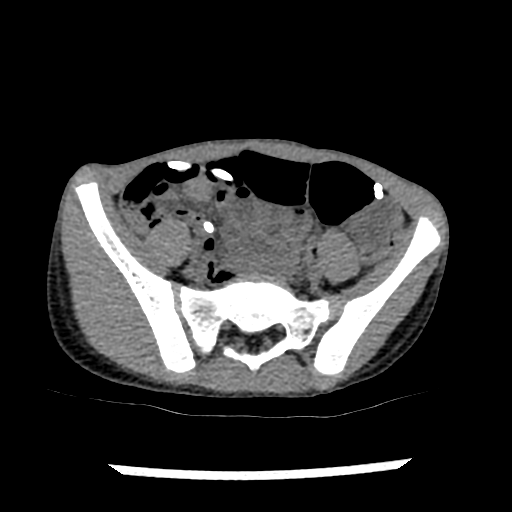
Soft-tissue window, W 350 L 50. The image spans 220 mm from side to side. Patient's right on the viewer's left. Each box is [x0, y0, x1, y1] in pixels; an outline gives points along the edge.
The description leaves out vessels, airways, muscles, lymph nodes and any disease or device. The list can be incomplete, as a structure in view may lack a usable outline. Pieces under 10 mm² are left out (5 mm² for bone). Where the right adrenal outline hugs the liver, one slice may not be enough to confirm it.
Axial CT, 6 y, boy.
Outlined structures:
The large intestine is at [118, 200, 147, 234]; outline 243,148 295,161 338,159 349,162 375,181 372,185 374,199 339,225 323,225 308,205 286,206 257,198 243,180 238,159; outline 398,228 403,229 405,231 398,245 381,261 369,267 362,267 359,263 359,260 362,257 373,252 391,230; about 14.7 cm² on this slice. Small intestine: outline 227,154 237,156 241,182 259,202 281,208 310,209 314,229 303,246 304,280 301,284 294,285 279,275 247,272 221,285 208,285 203,281 196,262 199,242 196,231 172,215 149,229 149,222 135,201 121,196 124,187 153,162 182,160 201,163; outline 387,195 390,195 398,203 403,214 404,222 389,228 373,248 361,254 358,252 357,247 344,228 344,225 351,218; about 29.8 cm² on this slice. Skeleton at outline 92,182 97,185 101,206 109,224 130,255 148,271 170,283 174,309 194,361 194,366 190,369 177,372 166,367 152,328 135,294 92,231 75,189; outline 240,282 270,283 302,302 325,300 328,317 317,325 304,346 286,349 257,368 251,369 224,351 230,348 241,356 268,352 287,336 286,328 280,322 248,331 229,318 223,319 217,328 214,344 205,351 196,342 182,313 181,288 213,291; outline 421,217 426,218 435,228 440,239 439,243 412,268 369,321 348,354 343,368 332,374 322,373 315,367 314,362 324,334 338,322 349,301 369,293 393,272 407,251. Outer skin contour at outline 210,140 291,142 315,150 340,152 414,182 441,205 449,232 441,284 423,330 397,361 368,379 323,395 291,399 214,399 156,393 115,383 81,367 64,352 53,334 48,317 46,270 56,213 68,181 90,164 124,164.